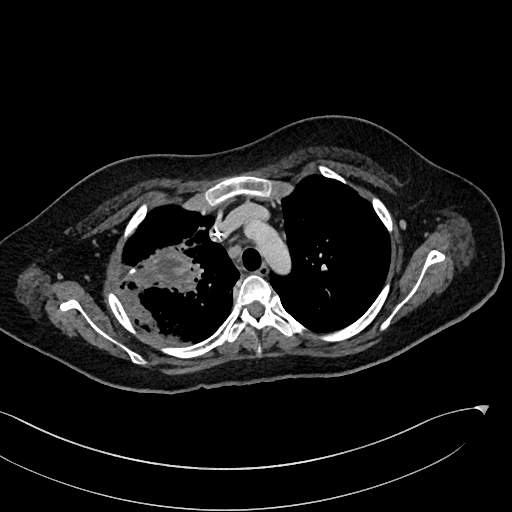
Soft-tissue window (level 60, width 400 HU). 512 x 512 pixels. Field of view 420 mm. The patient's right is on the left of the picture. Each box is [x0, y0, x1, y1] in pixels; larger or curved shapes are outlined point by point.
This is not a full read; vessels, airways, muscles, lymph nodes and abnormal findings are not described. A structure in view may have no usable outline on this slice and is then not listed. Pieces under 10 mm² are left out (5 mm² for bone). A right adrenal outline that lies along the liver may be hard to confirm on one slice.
CT, axial slice, 15 y, male, with contrast.
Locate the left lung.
Outline 309,176 336,180 356,192 371,205 389,237 389,266 379,292 354,321 329,331 311,329 293,317 284,308 271,283 273,277 284,278 292,271 282,201 with a hole 323,263 328,266 328,272 319,270; about 88.1 cm² on this slice.
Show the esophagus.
At [258, 266, 268, 276].
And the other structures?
- Spinal canal: outline 254,302 259,303 263,308 262,314 257,318 249,313 249,305
- Right lung: outline 165,204 176,204 186,210 212,216 209,237 223,246 239,272 232,288 229,314 211,335 196,343 162,333 141,303 138,291 151,286 174,288 183,293 191,291 203,272 199,264 184,253 180,244 156,249 135,265 128,265 122,260 127,240 152,209; about 59.9 cm² on this slice
- Skeleton: outline 71,299 74,299 79,304 86,316 101,331 111,339 119,342 130,351 137,354 145,361 145,363 141,364 133,361 130,355 122,347 118,346 113,341 110,341 95,330 85,316 77,308 70,308 64,311 60,309 60,305 62,303; outline 110,294 114,295 121,304 134,332 124,327 115,316 109,304; outline 144,205 146,208 144,217 126,235 126,228 130,220 137,211; outline 250,276 258,276 268,285 270,289 268,301 277,296 283,309 302,326 300,331 293,331 291,335 286,335 272,325 258,328 247,321 232,341 225,339 219,345 202,354 179,357 163,350 164,348 193,346 212,336 233,311 241,285 with a hole 254,299 259,300 265,306 264,314 260,320 257,322 245,309 241,316 244,322 239,325 235,324 233,322 241,306; outline 244,176 270,181 272,183 271,192 268,195 234,194 215,204 211,204 209,202 207,199 208,190 226,180; [320, 167, 344, 181]; outline 386,286 388,287 388,290 385,299 377,313 367,325 357,333 344,339 324,339 327,336 331,336 347,328 357,321 374,303; outline 375,199 378,200 384,206 389,214 392,224 390,230 385,225 374,208 373,201; outline 432,250 436,250 443,254 444,258 439,262 430,264 425,269 415,291 393,314 389,323 384,328 382,328 382,324 393,313 396,307 408,296 418,282 422,274 426,258
- Outer skin contour: outline 324,115 361,118 385,128 430,161 477,186 489,198 501,224 505,261 497,288 479,308 408,350 345,375 292,377 180,393 144,393 106,385 0,331 1,238 31,220 86,176 110,163 133,156 208,154 229,150 293,122